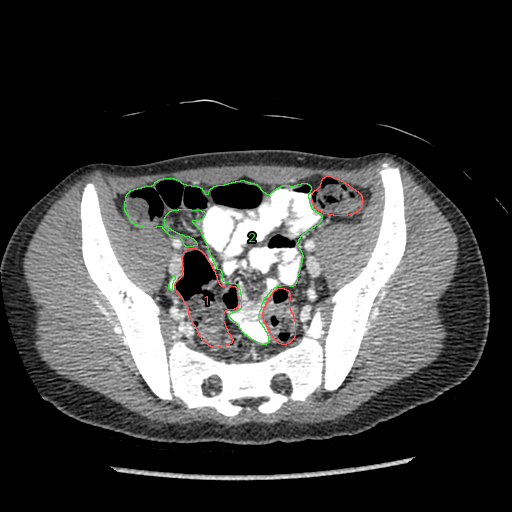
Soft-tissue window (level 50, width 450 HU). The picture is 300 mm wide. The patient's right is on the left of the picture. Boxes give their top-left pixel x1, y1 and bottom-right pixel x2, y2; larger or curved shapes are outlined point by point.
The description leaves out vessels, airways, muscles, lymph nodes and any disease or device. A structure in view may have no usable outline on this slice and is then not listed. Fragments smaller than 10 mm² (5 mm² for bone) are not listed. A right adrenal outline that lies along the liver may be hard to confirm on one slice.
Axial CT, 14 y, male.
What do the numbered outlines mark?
1: large intestine
2: small intestine
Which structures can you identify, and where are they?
Small intestine at outline [163, 178, 174, 178, 200, 187, 206, 194, 213, 186, 240, 180, 257, 184, 267, 194, 283, 185, 307, 183, 311, 186, 308, 195, 310, 205, 322, 219, 298, 240, 303, 257, 295, 285, 275, 287, 261, 305, 258, 316, 268, 335, 266, 344, 248, 337, 228, 316, 241, 307, 240, 290, 236, 284, 222, 280, 222, 273, 216, 268, 200, 230, 192, 222, 201, 219, 205, 214, 203, 211, 172, 210, 164, 218, 169, 228, 193, 238, 197, 243, 193, 246, 185, 246, 179, 237, 169, 235, 161, 226, 143, 227, 129, 219, 124, 210, 126, 194]; x1=168 y1=276 x2=175 y2=290. Large intestine: outline [188, 248, 199, 249, 205, 254, 222, 286, 235, 286, 237, 289, 238, 306, 226, 310, 223, 314, 223, 320, 233, 339, 229, 344, 212, 347, 201, 339, 189, 317, 186, 304, 175, 290, 174, 284, 182, 274, 182, 255]; outline [277, 288, 284, 288, 289, 291, 289, 306, 295, 320, 295, 336, 290, 342, 286, 344, 278, 343, 273, 338, 262, 316, 264, 306, 268, 298]; outline [325, 176, 337, 178, 358, 191, 362, 196, 362, 205, 360, 209, 347, 215, 327, 214, 318, 210, 312, 203, 311, 194, 320, 185, 322, 178]. The bones are at outline [383, 164, 396, 168, 400, 175, 406, 242, 396, 269, 373, 300, 358, 352, 342, 382, 332, 390, 324, 387, 326, 356, 323, 355, 321, 382, 304, 400, 291, 397, 294, 388, 286, 373, 276, 373, 271, 377, 269, 388, 285, 396, 286, 400, 270, 413, 258, 409, 270, 400, 265, 395, 230, 399, 228, 401, 233, 406, 241, 408, 233, 416, 226, 416, 213, 406, 188, 407, 174, 394, 171, 379, 171, 398, 163, 399, 157, 395, 135, 364, 115, 310, 89, 277, 85, 266, 80, 207, 87, 185, 92, 184, 95, 189, 102, 221, 119, 265, 129, 280, 143, 290, 159, 309, 157, 317, 166, 359, 170, 359, 169, 351, 174, 344, 179, 343, 216, 362, 238, 365, 267, 361, 297, 346, 303, 338, 310, 338, 306, 332, 317, 312, 324, 332, 316, 341, 322, 353, 326, 353, 325, 339, 336, 304, 332, 298, 367, 265, 367, 258, 371, 256, 379, 235, 385, 202, 380, 173, 385, 168] with a hole [216, 373, 222, 380, 222, 392, 206, 398, 199, 386, 205, 377]. The skin surface is at outline [260, 149, 294, 150, 337, 157, 393, 154, 420, 170, 460, 210, 477, 241, 489, 292, 487, 338, 469, 375, 437, 398, 360, 433, 264, 445, 144, 441, 82, 423, 53, 406, 37, 388, 22, 359, 1, 298, 1, 252, 25, 214, 64, 178, 91, 164, 137, 165, 191, 154].